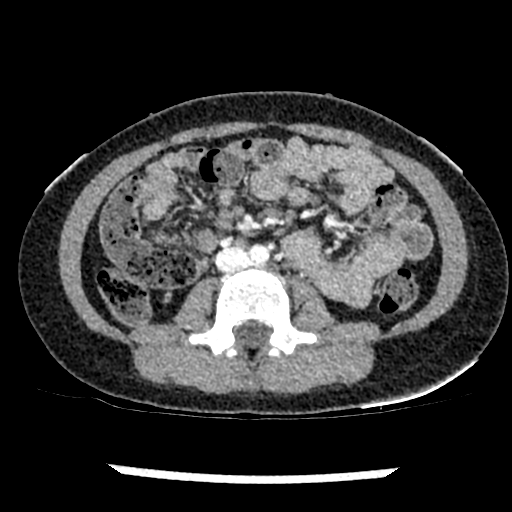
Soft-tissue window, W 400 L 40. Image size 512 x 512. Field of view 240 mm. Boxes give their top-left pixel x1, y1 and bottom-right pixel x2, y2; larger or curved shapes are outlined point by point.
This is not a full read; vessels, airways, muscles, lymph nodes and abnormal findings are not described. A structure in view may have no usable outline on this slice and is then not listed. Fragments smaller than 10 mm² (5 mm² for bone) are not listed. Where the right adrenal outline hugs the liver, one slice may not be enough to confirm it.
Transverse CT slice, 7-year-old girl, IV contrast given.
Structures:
- Large bowel: x1=95 y1=267 x2=151 y2=327; x1=377 y1=266 x2=418 y2=316
- Small bowel: outline [294, 135, 308, 144, 324, 142, 341, 147, 361, 146, 376, 155, 393, 169, 395, 180, 407, 192, 408, 200, 420, 206, 421, 220, 431, 228, 433, 244, 430, 254, 424, 259, 406, 259, 379, 276, 366, 307, 358, 308, 327, 298, 300, 270, 287, 262, 279, 241, 285, 234, 313, 226, 323, 241, 323, 254, 331, 260, 348, 263, 373, 232, 369, 216, 364, 212, 349, 216, 332, 202, 327, 195, 341, 189, 334, 183, 305, 183, 313, 194, 321, 198, 314, 207, 308, 204, 291, 207, 285, 199, 258, 199, 250, 191, 252, 166, 249, 163, 230, 198, 232, 221, 218, 235, 217, 247, 207, 261, 207, 268, 197, 279, 177, 289, 157, 289, 125, 276, 109, 260, 99, 236, 99, 216, 110, 194, 125, 178, 179, 148, 193, 145, 220, 147, 250, 137, 285, 142] with a hole [181, 171, 214, 188, 216, 218, 213, 223, 194, 230, 158, 231, 152, 225, 170, 211, 179, 198, 178, 175]
- Bone: outline [244, 270, 262, 270, 279, 280, 287, 296, 290, 323, 300, 332, 313, 334, 313, 342, 299, 343, 289, 353, 281, 351, 273, 355, 270, 353, 272, 327, 254, 318, 245, 319, 233, 327, 232, 355, 225, 351, 215, 353, 207, 344, 190, 341, 192, 335, 206, 332, 214, 325, 218, 292, 230, 277]
- Body surface (skin): outline [247, 91, 314, 92, 354, 102, 424, 138, 461, 170, 490, 211, 510, 255, 510, 300, 484, 351, 464, 372, 426, 395, 382, 407, 306, 416, 193, 413, 143, 405, 102, 393, 77, 379, 49, 352, 26, 313, 19, 287, 18, 262, 28, 222, 50, 184, 79, 157, 150, 114, 199, 97]